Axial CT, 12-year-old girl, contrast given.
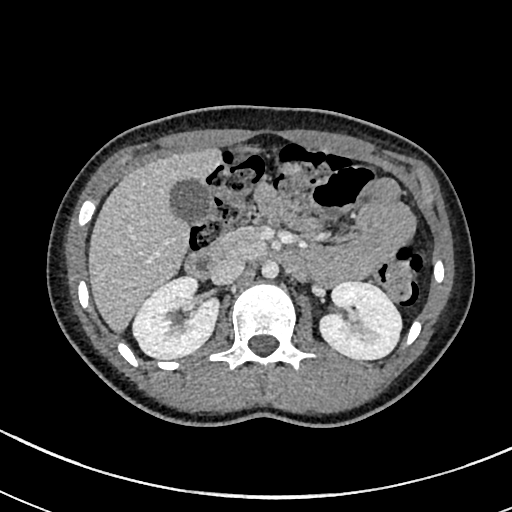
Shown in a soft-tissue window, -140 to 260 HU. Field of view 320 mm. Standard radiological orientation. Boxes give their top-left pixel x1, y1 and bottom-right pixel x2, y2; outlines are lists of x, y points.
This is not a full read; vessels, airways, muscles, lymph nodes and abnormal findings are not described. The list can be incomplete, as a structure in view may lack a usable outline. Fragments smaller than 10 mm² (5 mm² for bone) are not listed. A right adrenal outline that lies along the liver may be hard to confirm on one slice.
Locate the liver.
Outline [210, 148, 220, 151, 220, 160, 212, 170, 203, 177, 175, 177, 165, 190, 169, 211, 188, 227, 187, 243, 178, 271, 152, 289, 124, 328, 114, 332, 96, 308, 88, 277, 88, 244, 100, 208, 117, 184, 136, 168, 167, 156]; x1=233 y1=146 x2=261 y2=153.
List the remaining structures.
Spinal canal: outline [259, 334, 267, 334, 273, 336, 276, 340, 275, 349, 265, 356, 257, 355, 252, 351, 250, 347, 250, 342, 253, 337]
Gallbladder: outline [186, 177, 199, 180, 206, 187, 211, 199, 211, 211, 209, 215, 202, 221, 193, 224, 188, 224, 178, 218, 170, 208, 167, 198, 170, 186, 176, 180]
Pancreas: outline [245, 226, 265, 226, 260, 234, 260, 237, 266, 245, 266, 251, 263, 256, 255, 260, 245, 260, 231, 257, 226, 258, 216, 253, 215, 246, 224, 236, 236, 229]
Duodenum: outline [208, 247, 211, 247, 213, 249, 213, 251, 220, 258, 220, 260, 215, 266, 209, 278, 203, 281, 186, 272, 184, 269, 184, 263, 189, 254, 200, 252]; outline [270, 249, 274, 251, 291, 250, 299, 253, 304, 257, 307, 262, 307, 276, 304, 279, 297, 279, 292, 276, 277, 261, 268, 257, 267, 254]
Small intestine: outline [359, 164, 372, 166, 380, 178, 389, 176, 396, 180, 403, 203, 415, 216, 415, 232, 365, 278, 341, 280, 326, 289, 307, 280, 310, 265, 300, 250, 306, 249, 311, 242, 335, 245, 348, 242, 354, 236, 356, 212, 346, 212, 321, 231, 300, 233, 262, 221, 253, 192, 266, 181, 282, 198, 293, 198, 330, 174]
Large intestine: outline [223, 150, 239, 154, 259, 154, 264, 158, 265, 173, 250, 194, 257, 205, 258, 213, 249, 223, 228, 231, 197, 251, 189, 251, 190, 227, 204, 222, 212, 214, 213, 199, 204, 178, 221, 162]; outline [289, 142, 295, 142, 311, 150, 346, 156, 353, 161, 353, 164, 329, 173, 313, 186, 296, 195, 284, 197, 272, 186, 271, 182, 277, 170, 275, 165, 276, 150]; outline [402, 246, 416, 248, 420, 250, 425, 257, 425, 266, 418, 273, 416, 278, 420, 287, 420, 297, 415, 305, 411, 307, 400, 307, 397, 305, 373, 276, 374, 271]
Right kidney: outline [181, 276, 193, 278, 198, 287, 186, 304, 167, 315, 178, 324, 204, 301, 215, 296, 219, 300, 215, 327, 210, 337, 195, 351, 174, 359, 156, 359, 147, 355, 138, 345, 132, 333, 132, 322, 138, 309, 152, 292]
Left kidney: outline [348, 281, 365, 282, 379, 288, 401, 316, 402, 328, 397, 343, 390, 353, 382, 358, 351, 358, 330, 345, 320, 333, 319, 320, 324, 315, 340, 313, 345, 321, 349, 318, 347, 310, 336, 305, 331, 297, 336, 285]
Bones: x1=78 y1=281 x2=88 y2=307; outline [86, 201, 91, 202, 94, 205, 94, 209, 90, 218, 84, 224, 81, 225, 79, 222, 79, 214, 83, 204]; x1=118 y1=343 x2=137 y2=366; x1=158 y1=362 x2=178 y2=370; outline [260, 284, 273, 285, 281, 289, 291, 301, 295, 321, 290, 343, 297, 350, 314, 355, 303, 357, 297, 369, 281, 360, 266, 364, 247, 360, 231, 369, 226, 361, 210, 359, 212, 354, 225, 352, 231, 348, 235, 339, 232, 320, 234, 304, 243, 292] with a hole [260, 333, 269, 333, 280, 342, 278, 348, 265, 358, 257, 356, 247, 346, 247, 341]; x1=407 y1=322 x2=420 y2=343; x1=434 y1=261 x2=444 y2=282
Skin surface: outline [229, 104, 315, 108, 371, 122, 422, 148, 440, 166, 457, 194, 469, 229, 475, 267, 473, 294, 465, 319, 446, 350, 415, 385, 389, 406, 359, 421, 333, 427, 309, 427, 267, 417, 214, 427, 166, 421, 135, 406, 109, 386, 71, 345, 56, 319, 46, 280, 48, 243, 60, 203, 87, 162, 106, 143, 130, 128, 187, 110]